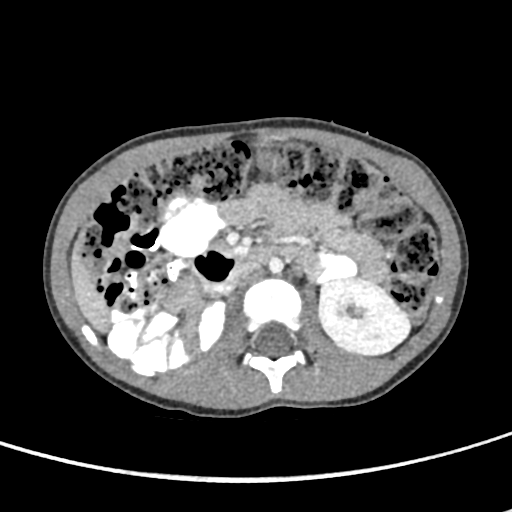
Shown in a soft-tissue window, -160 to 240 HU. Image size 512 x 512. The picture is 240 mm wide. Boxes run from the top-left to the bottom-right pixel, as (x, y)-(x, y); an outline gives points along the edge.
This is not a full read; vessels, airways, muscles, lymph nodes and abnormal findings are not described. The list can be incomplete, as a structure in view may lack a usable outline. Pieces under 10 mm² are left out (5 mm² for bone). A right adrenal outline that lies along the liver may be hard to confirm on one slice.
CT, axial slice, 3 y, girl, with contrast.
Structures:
The liver is at outline (77, 243) (79, 243) (79, 259) (91, 287) (109, 311) (110, 327) (105, 333) (97, 331) (87, 322) (80, 311) (74, 294) (71, 280) (71, 255) (72, 250); 3.6 cm². Large intestine at outline (235, 135) (256, 135) (273, 142) (294, 139) (342, 150) (360, 157) (390, 178) (425, 216) (437, 239) (441, 267) (425, 318) (415, 324) (392, 297) (389, 291) (392, 280) (390, 260) (374, 236) (342, 211) (320, 202) (300, 199) (274, 185) (248, 187) (235, 197) (215, 203) (190, 191) (172, 195) (156, 218) (159, 252) (167, 260) (189, 258) (189, 266) (162, 299) (127, 312) (109, 307) (92, 284) (80, 255) (81, 241) (78, 238) (81, 226) (97, 203) (115, 185) (158, 160) with a hole (260, 145) (274, 147) (280, 153) (282, 165) (276, 172) (265, 172) (257, 166) (255, 151); 60.6 cm². The small intestine is at outline (188, 270) (203, 297) (226, 302) (224, 328) (210, 350) (196, 361) (172, 371) (148, 369) (113, 354) (107, 342) (112, 329) (110, 311) (115, 309) (129, 314) (163, 301); outline (256, 187) (278, 188) (298, 200) (336, 210) (355, 223) (382, 247) (390, 268) (387, 288) (357, 275) (340, 275) (312, 283) (304, 269) (317, 261) (319, 251) (328, 250) (320, 238) (313, 234) (278, 233) (266, 219) (232, 225) (221, 237) (193, 255) (163, 255) (158, 217) (170, 199) (192, 193) (212, 204) (222, 204); 39.7 cm². Duodenum: outline (286, 244) (310, 248) (315, 253) (315, 261) (309, 265) (301, 265) (294, 258) (283, 253) (273, 255) (265, 263) (252, 260) (244, 261) (233, 270) (233, 293) (218, 298) (205, 296) (192, 272) (191, 259) (212, 248) (239, 256) (255, 247); 6.3 cm². Pancreas: (212, 241)-(230, 251). The stomach is at (256, 147)-(280, 171); 1.1 cm². Left kidney at outline (342, 277) (360, 278) (382, 288) (407, 317) (410, 326) (407, 336) (379, 355) (361, 355) (338, 346) (320, 324) (318, 310) (322, 284); 12.0 cm². Bones: (82, 325)-(97, 344); (132, 365)-(153, 375); (244, 279)-(300, 331); outline (297, 351) (301, 352) (304, 362) (301, 363) (297, 361) (283, 374) (281, 379) (281, 389) (275, 393) (271, 389) (270, 382) (267, 376) (262, 371) (252, 367) (248, 363) (244, 363) (247, 354) (250, 354) (253, 357) (266, 357) (274, 362) (281, 357) (293, 355); (436, 298)-(441, 301). The skin surface is at outline (285, 116) (326, 120) (377, 137) (417, 157) (438, 179) (460, 218) (468, 252) (463, 299) (442, 343) (407, 378) (366, 403) (319, 409) (273, 409) (228, 421) (154, 406) (101, 377) (77, 355) (62, 335) (44, 290) (46, 236) (66, 191) (103, 155) (143, 134) (181, 126).